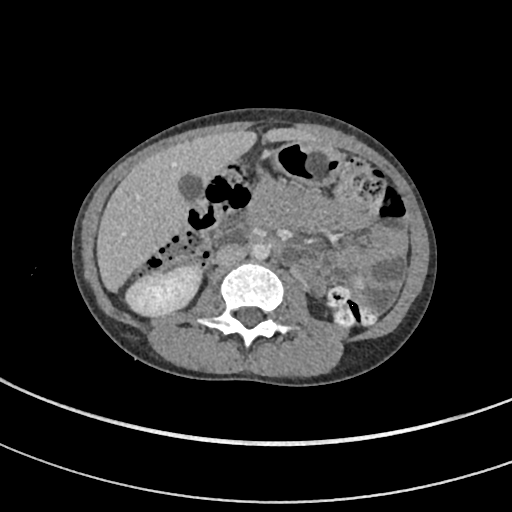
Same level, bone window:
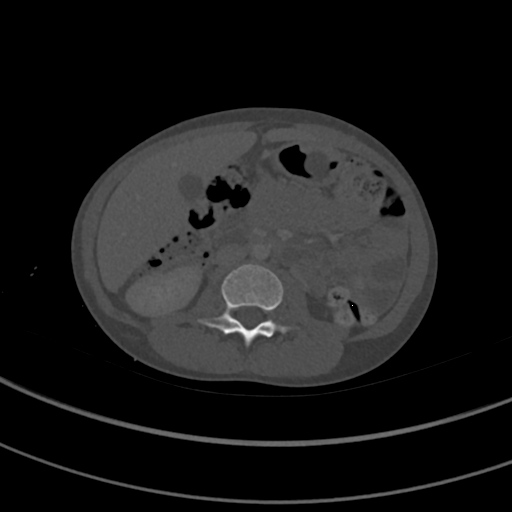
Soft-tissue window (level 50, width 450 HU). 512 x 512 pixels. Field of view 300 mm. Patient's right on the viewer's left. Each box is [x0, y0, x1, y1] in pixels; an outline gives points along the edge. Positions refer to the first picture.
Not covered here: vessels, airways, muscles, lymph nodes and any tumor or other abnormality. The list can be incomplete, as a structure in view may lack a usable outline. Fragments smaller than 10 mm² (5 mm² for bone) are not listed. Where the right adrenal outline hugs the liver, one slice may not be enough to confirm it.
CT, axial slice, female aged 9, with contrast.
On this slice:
| Structure | Location |
|---|---|
| Liver | outline 232,132 252,132 256,140 209,177 189,170 176,179 175,188 186,203 180,225 148,253 116,289 110,290 100,274 97,238 102,214 124,177 142,161 176,144 201,136; [267, 127, 320, 139] |
| Right kidney | outline 185,264 197,266 201,273 199,284 193,297 184,306 162,315 148,316 136,312 128,305 126,293 133,283 152,274 171,270 |
| Large intestine | outline 238,158 253,171 254,187 248,207 225,218 213,230 211,246 214,256 211,265 204,269 197,263 188,261 134,277 132,275 137,267 182,227 188,205 202,197 206,183; [324, 279, 376, 327]; [333, 157, 386, 207] |
| Gallbladder | [177, 174, 203, 200] |
| Duodenum | [214, 227, 248, 247] |
| Small intestine | outline 260,169 283,184 353,202 368,210 378,207 390,181 396,186 407,204 407,270 399,292 386,311 379,313 358,297 356,292 367,285 359,275 331,282 316,296 305,279 292,267 285,266 278,254 280,245 285,241 317,249 339,248 357,238 359,231 307,233 286,227 264,229 253,226 247,229 237,223 219,229 224,222 244,214 251,207 |
| Stomach | [273, 141, 344, 185] |
| Bones | outline 245,264 255,264 272,272 281,283 282,297 280,302 270,310 255,305 243,305 232,309 229,312 230,315 247,329 267,320 286,328 284,331 277,329 270,336 257,335 247,344 240,333 225,333 204,322 216,322 226,310 226,302 222,295 223,281 229,273 |
| Skin surface | outline 242,108 308,110 351,124 374,138 399,162 421,197 433,229 437,253 431,297 408,338 387,359 366,372 341,381 307,386 210,381 175,375 141,362 116,344 96,321 80,293 72,263 72,236 80,207 97,180 127,152 171,126 199,116 |